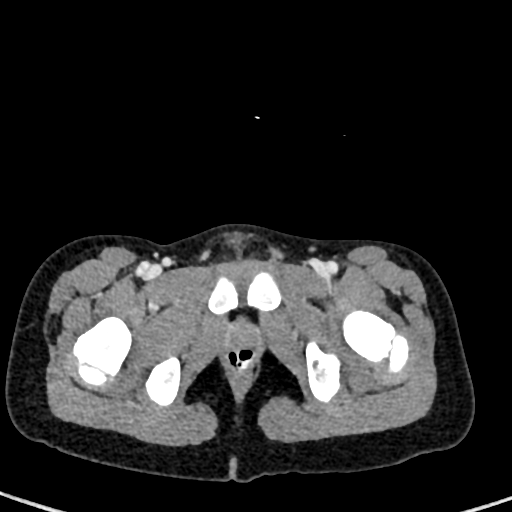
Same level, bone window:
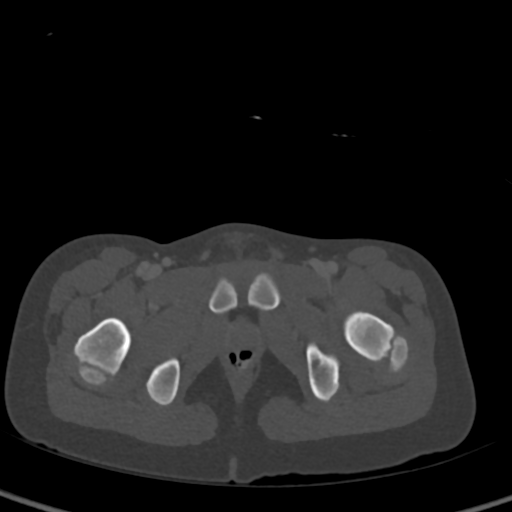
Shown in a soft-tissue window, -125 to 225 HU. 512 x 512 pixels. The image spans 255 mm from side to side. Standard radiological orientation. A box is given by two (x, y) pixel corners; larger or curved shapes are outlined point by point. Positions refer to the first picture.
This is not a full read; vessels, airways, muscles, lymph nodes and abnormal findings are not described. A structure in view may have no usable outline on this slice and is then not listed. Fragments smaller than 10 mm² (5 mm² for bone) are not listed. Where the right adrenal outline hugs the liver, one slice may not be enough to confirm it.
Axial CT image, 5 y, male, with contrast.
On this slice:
| Label | Position |
|---|---|
| Right proximal femur | outline (111, 317) (118, 319) (126, 326) (130, 336) (130, 344) (116, 373) (113, 376) (108, 374) (104, 382) (95, 385) (82, 377) (79, 371) (78, 358) (74, 353) (74, 346) (80, 336) (104, 319) |
| Rectum | outline (234, 348) (251, 348) (254, 352) (254, 361) (251, 366) (245, 371) (234, 372) (228, 366) (226, 360) (226, 353) (228, 350) |
| Prostate | outline (239, 315) (245, 316) (259, 330) (260, 342) (257, 345) (235, 347) (231, 347) (228, 345) (228, 326) |
| Left proximal femur | outline (353, 312) (373, 314) (388, 324) (394, 330) (396, 336) (400, 335) (406, 340) (408, 348) (407, 358) (396, 372) (393, 373) (388, 370) (390, 362) (388, 357) (383, 357) (378, 361) (371, 360) (359, 353) (347, 342) (343, 329) (344, 320) |
| Other bones | outline (171, 357) (176, 358) (179, 362) (180, 375) (178, 389) (175, 397) (170, 403) (167, 405) (160, 405) (149, 396) (146, 389) (146, 382) (152, 370) (158, 364); outline (221, 278) (225, 278) (232, 284) (237, 294) (237, 305) (222, 313) (215, 313) (209, 308) (208, 302); outline (260, 273) (266, 273) (270, 276) (280, 295) (280, 301) (278, 305) (270, 310) (262, 310) (248, 303) (247, 296) (249, 287) (254, 278); outline (311, 342) (314, 342) (323, 353) (332, 354) (335, 356) (339, 362) (339, 387) (327, 401) (318, 399) (313, 394) (309, 384) (306, 348) |
| Outer skin contour | outline (226, 224) (251, 224) (312, 238) (391, 242) (423, 257) (440, 277) (453, 305) (473, 385) (474, 414) (464, 437) (443, 451) (378, 470) (280, 475) (249, 483) (194, 483) (85, 463) (23, 436) (8, 414) (2, 384) (20, 304) (39, 266) (60, 247) (87, 236) (118, 234) (168, 242) |